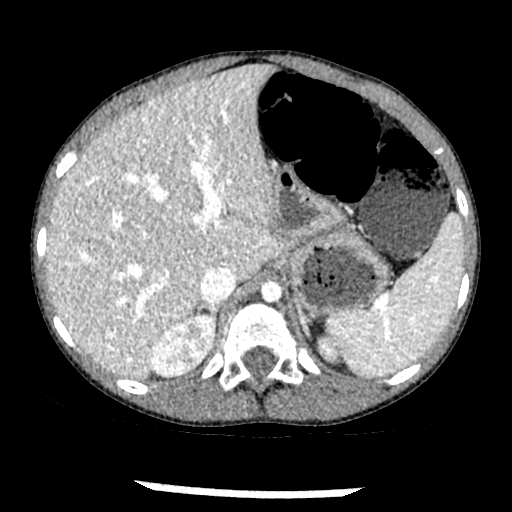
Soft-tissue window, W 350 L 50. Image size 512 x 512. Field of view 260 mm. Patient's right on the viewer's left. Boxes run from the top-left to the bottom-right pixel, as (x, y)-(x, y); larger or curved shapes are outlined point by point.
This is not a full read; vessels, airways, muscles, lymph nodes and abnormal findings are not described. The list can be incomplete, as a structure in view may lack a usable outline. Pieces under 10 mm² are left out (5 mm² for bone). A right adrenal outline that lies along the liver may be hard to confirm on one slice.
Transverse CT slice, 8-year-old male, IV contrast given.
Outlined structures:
| Structure | Location |
|---|---|
| Liver | outline (257, 64) (278, 67) (261, 84) (254, 107) (256, 136) (272, 185) (269, 226) (276, 247) (261, 267) (244, 281) (238, 281) (226, 266) (208, 269) (202, 275) (200, 297) (191, 311) (164, 328) (153, 341) (146, 377) (137, 378) (114, 371) (92, 357) (76, 341) (52, 295) (46, 267) (46, 246) (58, 192) (86, 149) (106, 129) (134, 109) (190, 82); area 120.2 cm² |
| Right kidney | outline (200, 314) (211, 316) (215, 322) (214, 338) (204, 357) (193, 368) (180, 375) (162, 376) (155, 373) (151, 368) (150, 360) (152, 348) (159, 336) (174, 324); area 7.4 cm² |
| Right adrenal | (196, 303)-(216, 316) |
| Vertebral canal | (241, 346)-(277, 374) |
| Large bowel | outline (283, 69) (357, 92) (382, 122) (405, 130) (431, 152) (444, 176) (449, 197) (432, 241) (417, 257) (397, 260) (384, 254) (366, 235) (358, 211) (353, 206) (305, 187) (289, 165) (269, 152) (260, 134) (257, 102) (267, 78); area 53.0 cm² |
| Stomach | outline (283, 170) (302, 188) (338, 208) (345, 216) (341, 228) (358, 238) (385, 267) (386, 283) (368, 305) (320, 313) (309, 309) (297, 298) (291, 277) (292, 262) (296, 250) (310, 236) (286, 237) (274, 227) (276, 180); area 23.9 cm² |
| Left adrenal | (294, 298)-(311, 339) |
| Left kidney | (316, 335)-(339, 363); area 1.2 cm² |
| Spleen | outline (450, 212) (457, 213) (461, 222) (463, 259) (457, 295) (447, 321) (429, 347) (403, 367) (376, 378) (358, 374) (346, 362) (326, 329) (326, 320) (347, 310) (381, 308) (398, 278) (431, 247) (444, 217); area 27.0 cm² |
| Bone | (37, 229)-(45, 254); (54, 318)-(72, 344); (56, 153)-(75, 175); (118, 380)-(146, 393); outline (253, 304) (271, 308) (282, 317) (296, 349) (307, 353) (317, 367) (317, 372) (312, 372) (298, 363) (296, 366) (302, 376) (299, 382) (293, 383) (271, 377) (270, 373) (279, 357) (272, 348) (257, 344) (245, 350) (240, 357) (249, 375) (232, 387) (225, 388) (222, 385) (221, 369) (209, 376) (203, 375) (212, 358) (224, 353) (227, 330) (233, 318); (390, 365)-(418, 383); (456, 191)-(467, 213); (458, 277)-(468, 304) |
| Body surface (skin) | outline (235, 50) (300, 52) (389, 84) (412, 101) (446, 137) (463, 166) (471, 188) (479, 224) (479, 275) (469, 314) (456, 343) (434, 373) (417, 388) (397, 401) (352, 421) (318, 427) (265, 423) (192, 427) (149, 417) (109, 397) (75, 369) (54, 341) (38, 305) (30, 264) (32, 218) (44, 175) (67, 137) (99, 103) (120, 88) (191, 58) |